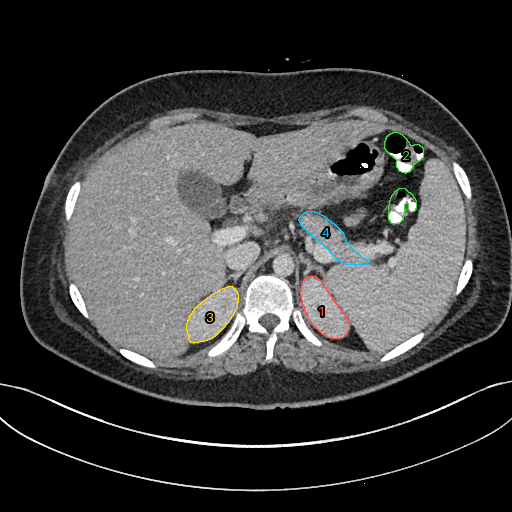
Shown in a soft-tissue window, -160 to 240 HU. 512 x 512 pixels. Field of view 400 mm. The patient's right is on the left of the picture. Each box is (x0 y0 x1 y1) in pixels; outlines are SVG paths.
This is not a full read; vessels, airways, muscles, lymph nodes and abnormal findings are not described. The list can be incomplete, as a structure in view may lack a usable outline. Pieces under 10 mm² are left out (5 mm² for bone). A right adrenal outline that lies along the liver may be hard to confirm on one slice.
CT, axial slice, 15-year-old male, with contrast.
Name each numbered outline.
1: left kidney
2: large bowel
3: right kidney
4: pancreas
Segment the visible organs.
- Vertebral canal: outline M266 313H271L275 315L278 319V323L272 328H266L259 323L260 317Z
- Liver: outline M342 120L373 122L385 129L351 141L309 173L271 186L256 185L248 178L249 160L243 164L242 177L232 184H223L194 167L177 169L175 197L187 211L207 222L210 238L223 250L226 270L222 281L206 293L188 314L184 324L188 345L183 353L168 359L149 357L122 345L98 324L84 301L72 269L70 232L84 182L105 153L140 134L192 124L215 125L265 137Z
- Gallbladder: outline M180 169H193L203 172L219 184L221 194L225 201V213L221 217L216 219L202 217L189 210L180 201L176 188V177Z
- Spleen: outline M430 158H436L447 167L461 195L465 214L463 260L455 284L436 315L414 335L387 350L375 351L362 339L336 298L328 271L335 264L372 265L386 270L395 267L397 252L418 216L421 204L419 188Z
- Stomach: outline M359 140L371 142L383 157L382 174L368 190L351 197L335 199L320 208L291 205L274 209L250 208L246 193L249 189L271 188L298 180L321 168L347 146Z
- Pancreas: outline M306 211L317 212L334 223L343 232L348 244L362 257L368 260V262L365 264H345L337 260L320 242L301 226L298 219Z
- Duodenum: outline M238 191H241L248 201L247 209L242 214L233 213L229 207L230 199Z
- Small bowel: outline M362 206L365 207L367 210L365 217L357 225L353 227L345 226L343 218L351 211Z
- Large bowel: outline M392 132H398L402 134L411 145L419 144L423 148V157L413 165L410 171L406 173L398 170L396 167V160L384 148L385 138L388 134Z; outline M398 188H405L413 195L416 200V208L414 211L411 212L409 211L408 204L406 203L404 205L403 219L399 223L394 224L391 223L388 219V205L391 195Z
- Right adrenal: outline M236 271L243 272L238 277L236 282H234L233 279L230 277L224 284L215 291H213V289L216 288L228 276Z
- Left adrenal: outline M301 253L314 263L323 267L324 276H321L313 270H309L304 275L303 272L306 269V264L302 262L299 257Z
- Right kidney: outline M227 286H232L238 293L237 307L233 315L225 326L212 338L204 341L190 342L186 330V323L190 314L203 300Z
- Left kidney: outline M307 276H316L345 314L349 322V329L343 337L330 338L325 336L308 319L300 296L302 281Z
- Bone: outline M76 183L79 184V192L73 210L68 218L66 214V199L71 188Z; outline M72 284L77 288L83 300L87 316L79 310L72 300L70 295V286Z; outline M122 349L129 350L143 356L153 364V367L142 365L128 359L121 353L120 350Z; outline M238 314L244 319V321L243 326L235 341L220 354L214 356L209 355L210 350L216 346L231 329Z; outline M260 276L278 278L289 288L292 307L288 319V328L286 330L278 332L274 330L280 322V318L275 313L267 310H264L258 318V323L265 331H250L249 329L250 325L244 313L246 293L250 284Z; outline M274 334L276 336V340L273 345V352L271 357L267 359L266 343Z; outline M295 311H298L300 313L306 327L319 341V345L312 343L301 332L295 321Z; outline M419 333L423 335L416 344L392 358L382 360V358L395 347Z; outline M455 164L461 168L467 178L470 193L469 197L463 191L456 177L454 170Z; outline M468 260L471 262V273L465 285L457 293L456 291L458 286V280L462 268Z
- Body surface (skin): outline M306 68H354L401 78L440 102L474 139L493 173L510 219L511 307L499 328L482 342L371 393L323 405L265 410L201 407L157 399L99 377L45 349L30 332L22 312V257L46 177L78 127L110 97L154 76L189 70L291 72Z